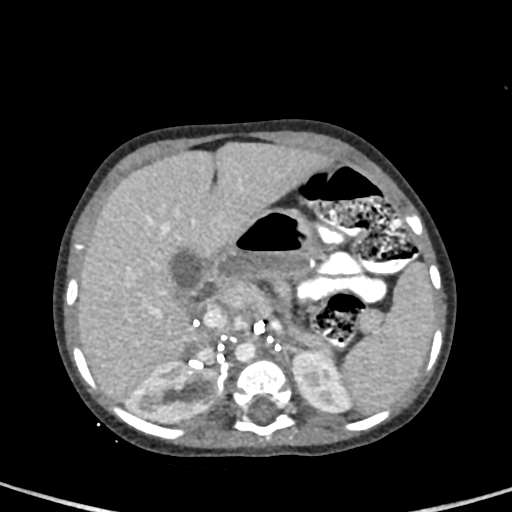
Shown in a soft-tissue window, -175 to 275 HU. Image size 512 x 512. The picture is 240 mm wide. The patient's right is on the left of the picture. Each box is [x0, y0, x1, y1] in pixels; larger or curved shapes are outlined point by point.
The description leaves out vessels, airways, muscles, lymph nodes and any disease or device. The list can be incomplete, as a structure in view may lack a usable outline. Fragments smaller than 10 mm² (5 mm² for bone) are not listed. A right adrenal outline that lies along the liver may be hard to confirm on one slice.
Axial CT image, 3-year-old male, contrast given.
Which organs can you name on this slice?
Spinal canal, liver, gallbladder, spleen, stomach, pancreas, duodenum, small intestine, large intestine, right adrenal gland, left adrenal gland, right kidney and left kidney.
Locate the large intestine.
Outline 344,163 361,170 377,183 419,245 420,254 395,273 373,274 367,271 352,254 354,240 320,221 294,197 295,189 312,173; [309, 290, 367, 347].
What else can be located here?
- Spinal canal: [249, 397, 277, 424]
- Liver: outline 230,143 286,146 323,156 332,162 305,176 251,219 211,257 202,259 182,246 171,252 166,262 170,281 192,326 206,333 205,342 185,347 178,357 158,365 121,401 116,401 95,379 79,332 81,276 98,217 118,184 141,168 184,152 217,152
- Gallbladder: [168, 248, 202, 290]
- Spleen: outline 414,262 425,266 431,288 434,323 429,349 410,387 387,408 366,414 352,397 342,372 342,362 350,350 366,337 360,329 365,313 371,309 384,314 390,311 395,286 405,269
- Stomach: outline 271,208 295,208 310,223 319,245 315,268 298,278 220,280 213,276 211,267 217,255 249,223
- Pancreas: outline 231,281 244,281 256,286 286,308 293,323 299,329 322,338 330,346 335,355 332,356 322,349 310,347 291,336 286,331 281,317 276,312 270,314 258,313 248,309 229,307 223,304 221,301 222,289
- Duodenum: outline 206,270 214,279 222,281 223,284 219,291 218,300 207,303 201,315 198,316 188,312 184,308 181,299 181,293 193,292 198,289 204,280 204,272
- Small intestine: outline 314,221 348,237 349,253 354,260 370,277 385,280 387,289 381,300 368,303 349,288 332,291 315,304 294,308 289,308 276,299 267,280 286,280 293,286 295,280 312,274 320,263 321,245 313,225
- Right adrenal gland: [218, 362, 227, 394]
- Left adrenal gland: [282, 343, 301, 363]
- Right kidney: outline 171,361 181,362 199,371 207,368 217,371 216,384 219,391 214,401 203,411 171,424 157,423 131,412 125,405 131,392 153,372
- Left kidney: outline 303,350 322,352 332,359 350,394 353,405 349,409 340,412 324,411 311,405 300,394 293,374 292,360 297,353
- Bones: [66, 280, 77, 304]; [74, 348, 95, 387]; outline 114,408 123,410 144,421 163,428 181,430 182,433 174,438 165,438 158,435 147,433 134,427 122,419 115,412; outline 262,360 270,361 281,370 285,380 278,391 283,392 289,390 289,398 286,403 279,406 277,403 278,401 276,399 272,399 273,396 270,393 256,393 245,404 246,407 244,408 234,398 235,393 245,393 241,387 238,387 238,379 245,368 257,361; outline 282,414 289,418 293,423 291,425 274,430 269,435 268,438 265,435 260,435 250,430 239,430 235,426 237,422 242,422 245,417 253,424 265,427 273,423; [346, 411, 388, 430]; [406, 216, 421, 234]; [428, 331, 441, 369]; [429, 266, 440, 288]
- Skin surface: outline 290,118 326,122 364,139 396,168 428,211 449,257 456,292 453,338 439,381 422,408 401,427 376,441 338,453 309,457 185,458 142,449 118,436 93,414 74,387 58,349 53,320 53,284 58,252 70,216 102,162 122,144 141,134 173,126